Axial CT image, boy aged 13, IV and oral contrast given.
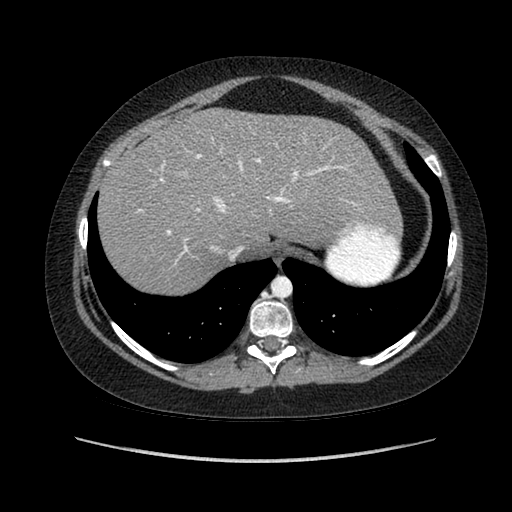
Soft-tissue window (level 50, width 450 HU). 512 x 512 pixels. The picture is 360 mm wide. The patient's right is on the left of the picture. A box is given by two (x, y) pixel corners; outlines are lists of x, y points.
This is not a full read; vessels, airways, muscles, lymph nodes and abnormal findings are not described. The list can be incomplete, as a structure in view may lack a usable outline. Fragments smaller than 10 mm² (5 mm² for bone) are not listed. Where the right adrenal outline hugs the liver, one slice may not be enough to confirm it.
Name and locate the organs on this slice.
Right lung at outline (93, 204) (97, 235) (105, 258) (127, 285) (142, 294) (182, 298) (201, 290) (227, 268) (261, 260) (270, 260) (275, 265) (275, 273) (251, 302) (241, 328) (226, 347) (202, 361) (175, 361) (145, 347) (111, 317) (98, 296) (88, 263) (88, 213). Liver: outline (209, 108) (311, 115) (346, 126) (366, 144) (385, 175) (399, 208) (403, 235) (398, 237) (369, 219) (355, 218) (324, 246) (277, 239) (264, 257) (228, 265) (200, 287) (183, 295) (157, 295) (132, 287) (114, 269) (100, 240) (100, 186) (114, 168) (139, 146) (182, 118). Vertebral canal: outline (270, 335) (275, 336) (282, 342) (282, 347) (280, 350) (274, 353) (267, 352) (262, 347) (263, 340). Esophagus at (272, 252)-(283, 264). Left lung at outline (405, 144) (435, 175) (445, 200) (449, 236) (441, 285) (428, 311) (390, 345) (365, 355) (336, 353) (318, 344) (298, 322) (294, 310) (294, 285) (282, 263) (289, 258) (304, 262) (321, 269) (336, 282) (358, 289) (386, 286) (409, 276) (428, 249) (434, 214) (430, 194) (408, 164). Stomach: outline (354, 221) (364, 222) (382, 230) (396, 238) (399, 244) (399, 259) (392, 274) (387, 280) (376, 285) (367, 287) (349, 285) (336, 279) (326, 268) (327, 250). Bone: outline (83, 219) (85, 219) (87, 222) (87, 239) (85, 245) (83, 246) (80, 242) (79, 237) (80, 223); outline (113, 324) (117, 325) (157, 361) (167, 364) (173, 367) (173, 369) (167, 369) (146, 359) (134, 351) (116, 333); outline (250, 346) (255, 346) (264, 356) (267, 357) (277, 356) (289, 346) (292, 346) (295, 349) (295, 352) (292, 355) (281, 360) (275, 366) (275, 370) (273, 372) (270, 367) (262, 360) (249, 353) (248, 348); outline (264, 301) (280, 303) (287, 310) (291, 321) (291, 330) (286, 335) (279, 336) (272, 333) (258, 335) (251, 329) (250, 318) (254, 306) (257, 303) (261, 303); outline (410, 333) (413, 333) (412, 338) (401, 349) (392, 355) (372, 365) (362, 362) (365, 359) (377, 356); (426, 156)-(440, 174); (448, 234)-(456, 262). Body surface (skin): outline (231, 56) (317, 58) (373, 74) (412, 96) (433, 118) (457, 154) (477, 196) (485, 226) (485, 294) (479, 324) (467, 352) (447, 376) (429, 389) (378, 409) (339, 417) (218, 421) (156, 411) (123, 401) (86, 378) (62, 348) (48, 310) (44, 259) (54, 207) (78, 155) (97, 130) (141, 90) (184, 68).